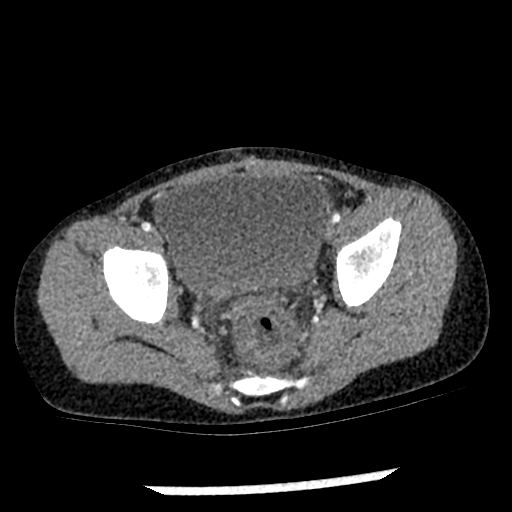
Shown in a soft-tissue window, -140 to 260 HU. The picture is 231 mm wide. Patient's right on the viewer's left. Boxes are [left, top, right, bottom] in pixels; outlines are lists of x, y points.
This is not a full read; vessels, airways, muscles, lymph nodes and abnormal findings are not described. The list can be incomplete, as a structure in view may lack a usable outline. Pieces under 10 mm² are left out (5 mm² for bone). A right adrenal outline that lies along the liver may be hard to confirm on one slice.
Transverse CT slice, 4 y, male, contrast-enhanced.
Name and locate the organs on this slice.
- Urinary bladder: outline 246,173 296,176 323,188 328,206 313,268 304,280 289,286 251,286 199,295 181,279 170,246 154,217 154,210 164,196 182,186 208,178
- Rectum: outline 262,291 277,296 289,307 298,330 297,346 292,358 274,370 259,370 240,360 230,344 227,333 228,304 240,296
- Bones: outline 116,246 128,250 154,252 164,261 168,289 166,307 158,321 148,323 132,318 110,295 104,277 103,255; outline 256,376 264,379 267,377 271,377 294,383 304,378 306,380 301,387 291,384 281,389 263,394 247,394 233,386 233,384 239,380 245,378 252,378; [281, 396, 287, 403]; outline 389,217 398,221 401,226 390,272 367,300 359,305 349,306 344,301 338,285 336,267 338,253 344,246 364,236
- Skin surface: outline 246,146 281,147 322,154 414,180 442,197 469,229 485,271 489,319 478,353 456,374 418,391 295,420 225,427 193,426 86,417 55,407 45,398 30,374 14,329 16,289 31,252 67,216 154,170 199,154